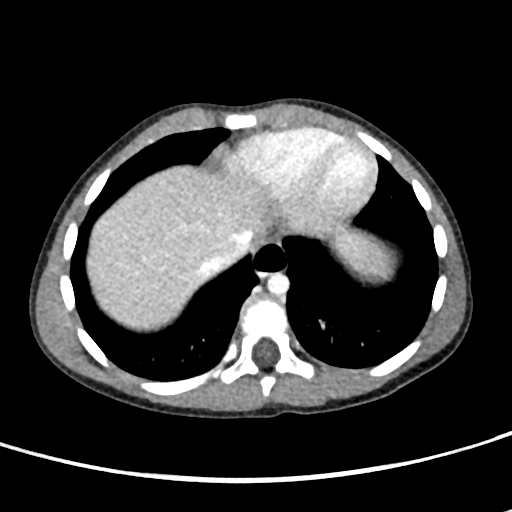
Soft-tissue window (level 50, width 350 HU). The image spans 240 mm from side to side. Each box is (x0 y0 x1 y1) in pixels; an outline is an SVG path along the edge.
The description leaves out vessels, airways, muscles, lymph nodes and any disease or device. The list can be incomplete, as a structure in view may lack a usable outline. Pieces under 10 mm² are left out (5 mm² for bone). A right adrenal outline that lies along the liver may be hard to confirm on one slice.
Pediatric CT, axial slice, 3 y, female, contrast given.
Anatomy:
| Label | Position |
|---|---|
| Right lung | outline M214 128L225 130L227 135L204 157L195 163L168 165L138 179L98 215L89 230L83 257L89 295L106 319L139 336H154L172 328L202 288L244 260L255 263L253 272L257 281L243 300L227 346L213 366L179 379L160 380L137 375L110 359L84 326L71 278L78 232L108 179L125 162L167 136Z; 30.4 cm² |
| Left lung | outline M378 157L386 160L411 186L424 210L433 233L438 276L427 319L410 343L375 365L338 367L311 355L291 328L286 310L290 286L288 274L294 264L289 239L305 240L328 249L362 283L377 285L389 281L398 266L397 251L356 224L375 189Z; 39.3 cm² |
| Heart | outline M299 127H318L348 136L363 144L375 160L376 180L369 197L354 214L335 225L318 229L292 226L272 197L227 175L220 168V154L234 142L274 130Z; 24.6 cm² |
| Esophagus | (253 242 287 277); 2.1 cm² |
| Liver | outline M175 167L220 174L253 188L276 203L291 228L318 231L344 223L357 226L401 250L397 268L389 258L377 256L363 267L359 273L361 279L356 281L318 237L268 229H239L232 234L234 247L231 250L207 257L199 263L196 272L201 283L171 323L149 333L128 329L106 315L94 300L85 266L90 237L102 215L129 191L144 180Z; 48.5 cm² |
| Spleen | (361 258 392 283); 1.4 cm² |
| Bones | (60 276 74 309); (63 223 77 259); (78 329 107 365); (85 170 109 204); outline M205 374L209 375L202 383L191 389L177 394H157L148 391L142 386V384L144 383L177 382L188 380Z; outline M266 300L274 302L283 310L286 323L284 333L288 337V346L299 360L312 367L313 374L307 378L289 371L279 372L276 369L281 357L279 347L270 336L262 335L251 347V360L257 371L255 373H244L226 383L222 380L221 374L239 359L242 352V341L247 335L243 327L244 317L251 306L259 301Z; (224 344 236 360); (226 115 255 128); (261 376 274 395); (358 132 390 159); outline M414 342L419 343L416 350L396 368L379 376L372 375L370 373L373 369Z; (412 180 431 210); (432 276 446 310); (434 225 446 256) |
| Skin surface | outline M283 98L326 102L360 116L408 151L439 187L457 221L471 278V317L456 349L432 370L363 407L332 415H284L239 422L192 421L147 413L82 385L56 367L39 346L32 330L30 286L50 225L80 176L131 128L166 108L190 103L251 104Z |